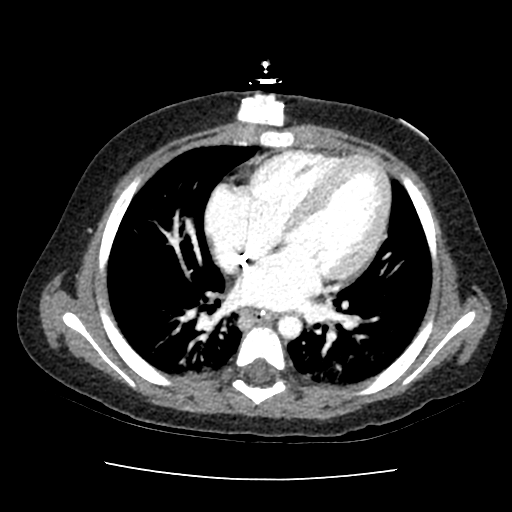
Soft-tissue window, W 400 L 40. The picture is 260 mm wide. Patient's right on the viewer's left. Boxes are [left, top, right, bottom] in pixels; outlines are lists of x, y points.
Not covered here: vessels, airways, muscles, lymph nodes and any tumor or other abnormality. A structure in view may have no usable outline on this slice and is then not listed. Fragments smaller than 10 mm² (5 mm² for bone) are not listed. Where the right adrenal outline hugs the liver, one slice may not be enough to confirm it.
Pediatric CT, axial slice, male aged 4, with intravenous contrast.
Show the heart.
Outline 281,148 369,156 380,164 390,186 385,230 370,262 346,285 318,303 296,312 236,303 230,296 226,274 210,253 204,230 205,210 219,183 246,161.
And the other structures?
Right lung: outline 215,146 254,150 213,186 202,211 202,235 211,262 223,279 223,288 219,291 207,289 195,305 184,306 178,315 169,313 169,319 163,324 175,322 175,326 154,344 147,353 151,356 144,356 123,332 120,326 123,320 116,317 112,308 108,266 114,240 132,201 167,164 191,150 with a hole 176,203 196,217 199,229 198,240 204,260 202,271 197,266 189,242 181,244 186,264 194,269 192,284 183,277 172,248 163,245 163,235 148,221 155,216 165,226; outline 192,322 193,323 190,329 195,334 188,341 185,346 185,350 179,355 179,357 177,359 169,360 166,358 163,361 156,359 155,356 158,347 169,338 173,338 177,335 181,336 182,329 187,324; outline 233,328 240,334 239,342 235,350 227,356 217,359 215,361 209,358 207,359 204,353 209,344 211,336 215,335 218,340 223,342 226,339 226,337 230,334 229,330
Vertebral canal: [249, 363, 269, 383]
Esophagus: [250, 309, 277, 325]
Left lung: outline 309,335 313,335 322,339 322,343 319,346 317,352 319,354 320,363 325,363 325,366 321,369 314,369 310,371 305,368 305,365 310,357 306,350 306,337; outline 393,182 411,201 425,237 431,269 427,304 406,345 379,370 363,367 361,376 354,379 350,371 357,356 376,361 375,354 367,345 373,335 362,328 381,321 384,311 381,309 374,315 363,317 351,309 348,299 338,304 334,301 370,267 389,237 with a hole 389,249 393,253 387,272 401,259 405,261 391,277 377,279 384,263 379,259; [334, 332, 356, 357]
Bone: outline 67,312 72,313 77,317 99,348 109,360 133,382 133,385 131,385 105,361 97,350 82,334 64,322 63,316; outline 135,181 137,182 137,185 119,221 103,266 100,267 100,247 103,232 108,218 122,193; outline 102,311 109,318 113,326 125,342 148,365 162,376 168,382 167,384 158,384 148,381 136,373 124,361 114,347 106,332 101,315; outline 237,380 241,380 248,387 252,388 271,388 278,381 280,381 285,387 282,391 264,399 259,403 256,403 234,387 233,383; outline 254,328 268,328 277,336 283,357 283,367 281,369 278,369 269,363 264,357 257,357 242,366 237,363 242,343 246,336; outline 267,132 288,132 292,135 293,140 289,145 285,146 266,145 261,141 261,136; outline 430,322 431,330 415,359 406,370 397,379 384,388 371,393 361,393 367,389 383,372 404,353; outline 468,312 474,313 474,317 470,324 453,335 411,380 407,383 404,383 404,380 424,362 457,321; outline 405,179 408,179 416,187 430,212 435,230 435,254 433,254 431,250 418,212 404,183
Body surface (skin): outline 253,89 343,102 399,118 419,130 446,159 469,200 506,295 497,338 482,372 470,386 400,420 347,435 229,435 175,429 132,419 66,387 30,357 18,332 20,296 76,185 96,154 124,128 160,108 217,92